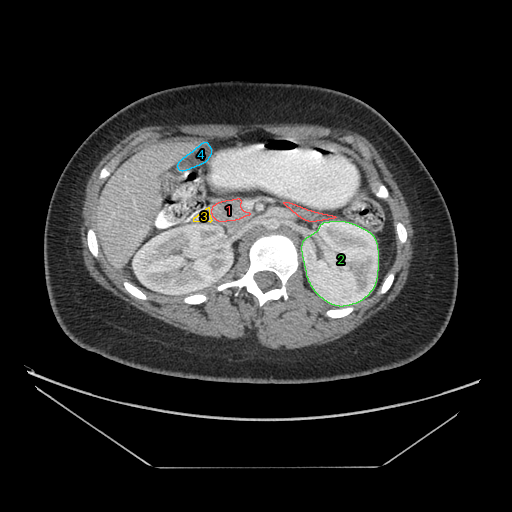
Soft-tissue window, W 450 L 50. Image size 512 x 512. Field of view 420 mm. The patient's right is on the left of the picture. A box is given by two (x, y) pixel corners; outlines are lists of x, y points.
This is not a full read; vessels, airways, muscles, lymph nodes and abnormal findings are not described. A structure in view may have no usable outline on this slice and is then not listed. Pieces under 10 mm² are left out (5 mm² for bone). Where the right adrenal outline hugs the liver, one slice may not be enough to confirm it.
Transverse CT slice, 13 y, female, IV and oral contrast given.
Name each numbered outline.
1: pancreas
2: left kidney
3: duodenum
4: gallbladder
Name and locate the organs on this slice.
Spinal canal: outline (260, 271) (273, 272) (275, 277) (274, 284) (267, 288) (259, 286) (256, 280) (256, 274)
Liver: outline (178, 141) (198, 143) (160, 175) (159, 210) (118, 271) (108, 261) (98, 237) (95, 222) (98, 198) (108, 180) (130, 157) (146, 148)
Gallbladder: outline (203, 142) (207, 142) (211, 148) (211, 154) (208, 159) (205, 162) (189, 169) (182, 171) (179, 170) (177, 167) (178, 162)
Stomach: outline (283, 137) (320, 142) (342, 152) (359, 171) (359, 186) (353, 197) (341, 207) (322, 210) (259, 189) (220, 193) (210, 186) (207, 167) (214, 153)
Pancreas: outline (237, 198) (241, 200) (241, 208) (244, 211) (249, 212) (249, 215) (246, 215) (239, 219) (226, 221) (218, 221) (212, 216) (211, 209) (213, 205) (221, 201); outline (283, 202) (289, 202) (308, 210) (336, 217) (316, 221) (308, 221) (298, 216)
Duodenum: outline (208, 207) (209, 214) (212, 220) (210, 222) (193, 221) (194, 217)
Large intestine: outline (201, 166) (204, 167) (204, 181) (207, 192) (207, 203) (204, 209) (184, 223) (165, 228) (156, 227) (154, 223) (164, 201) (163, 175) (167, 172) (182, 174); outline (360, 195) (365, 195) (373, 198) (383, 208) (385, 213) (385, 222) (382, 227) (376, 232) (351, 219) (344, 213) (344, 210)
Right kidney: outline (204, 223) (221, 226) (231, 244) (232, 264) (219, 279) (185, 294) (160, 293) (140, 282) (132, 261) (147, 242) (173, 228)
Left kidney: outline (329, 221) (355, 224) (370, 232) (377, 243) (378, 270) (375, 285) (362, 300) (349, 305) (339, 306) (324, 300) (314, 291) (306, 276) (302, 241) (315, 232) (320, 224)
Bones: outline (90, 230) (94, 233) (96, 237) (98, 245) (97, 255) (94, 255) (91, 252) (87, 243) (88, 232); (100, 169)-(109, 177); outline (125, 282) (137, 288) (145, 295) (145, 299) (138, 298) (132, 295) (125, 288); outline (195, 294) (201, 294) (206, 298) (205, 300) (197, 304) (187, 303) (184, 300) (190, 295); outline (269, 235) (282, 235) (293, 243) (297, 253) (297, 267) (285, 283) (282, 282) (274, 271) (268, 269) (257, 271) (253, 275) (253, 279) (263, 293) (284, 287) (287, 297) (284, 298) (281, 295) (277, 299) (268, 300) (260, 305) (259, 300) (247, 290) (245, 285) (241, 287) (238, 285) (229, 286) (219, 290) (218, 286) (236, 281) (244, 276) (250, 266) (249, 254) (251, 247) (258, 239); outline (346, 307) (350, 307) (352, 310) (343, 317) (333, 318) (327, 314) (329, 310) (343, 309); (376, 186)-(387, 197); (381, 274)-(393, 292); (397, 223)-(407, 242)
Skin surface: outline (224, 80) (308, 84) (352, 96) (376, 110) (422, 162) (445, 202) (453, 226) (457, 248) (457, 291) (445, 329) (435, 343) (417, 358) (364, 377) (326, 383) (210, 383) (165, 377) (120, 365) (81, 347) (64, 332) (52, 310) (46, 286) (44, 230) (52, 195) (66, 165) (104, 121) (136, 100) (168, 88)